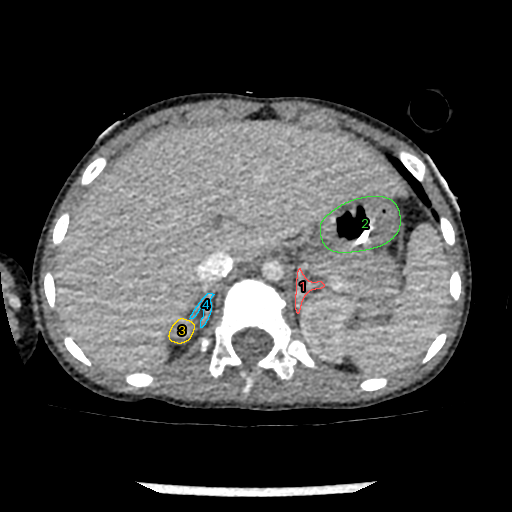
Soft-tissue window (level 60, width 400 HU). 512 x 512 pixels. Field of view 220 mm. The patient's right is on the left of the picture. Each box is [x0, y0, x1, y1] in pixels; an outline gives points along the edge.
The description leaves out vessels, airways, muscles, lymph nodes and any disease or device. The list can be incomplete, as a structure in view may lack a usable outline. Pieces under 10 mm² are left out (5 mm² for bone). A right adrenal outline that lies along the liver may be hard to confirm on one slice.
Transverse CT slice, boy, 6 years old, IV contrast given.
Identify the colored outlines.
1: left adrenal gland
2: stomach
3: right kidney
4: right adrenal gland
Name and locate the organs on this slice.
- Liver: outline 256,120 282,122 355,140 385,163 409,195 399,198 364,194 348,198 291,237 248,259 235,259 220,249 210,251 196,266 199,291 195,300 167,330 166,358 156,365 136,370 119,369 100,362 83,349 67,330 56,300 58,258 79,205 118,160 156,136
- Right kidney: [168, 318, 194, 343]
- Right adrenal gland: [189, 293, 214, 327]
- Spinal canal: [231, 327, 272, 361]
- Left adrenal gland: [295, 268, 324, 313]
- Left kidney: outline 319,292 340,295 354,304 353,312 345,327 344,357 339,363 328,363 316,357 308,347 302,334 300,326 302,307 309,297
- Pancreas: outline 313,251 375,252 390,256 396,264 402,283 393,310 383,316 361,317 358,314 358,305 351,298 350,287 345,280 339,277 323,277 310,267 306,258
- Stomach: outline 366,196 383,196 396,204 400,215 397,233 386,243 370,249 351,252 337,252 328,249 320,236 320,223 323,218 341,204
- Spleen: outline 422,223 434,227 445,253 447,293 443,318 429,344 405,367 387,373 363,371 348,353 348,331 361,320 385,319 394,313 406,288 408,242 412,232
- Left lung: outline 394,160 400,162 403,167 418,182 426,197 427,203 422,200 422,198 410,184 410,182 398,170 398,168 393,163
- Skeleton: [44, 273, 56, 307]; [53, 214, 69, 244]; [64, 337, 90, 365]; [81, 158, 105, 184]; [126, 373, 152, 387]; [202, 339, 208, 350]; outline 248,279 260,281 273,288 285,302 281,316 291,331 288,344 294,340 301,342 314,363 313,367 297,358 290,377 282,378 272,367 258,365 271,351 274,339 262,328 245,326 231,336 231,345 240,363 226,364 220,374 215,377 212,375 209,367 216,347 215,330 222,321 227,293 236,283; [244, 379, 250, 391]; [361, 378, 386, 391]; [400, 152, 424, 180]; [423, 334, 446, 362]; [440, 218, 454, 244]; [449, 272, 460, 299]
- Outer skin contour: outline 203,92 300,96 334,102 388,124 427,155 459,210 471,266 471,297 463,331 448,361 432,379 409,393 359,409 190,409 155,400 120,401 106,397 79,383 48,353 28,349 17,341 1,308 4,304 0,282 1,256 22,261 34,252 58,193 80,159 107,128 162,100